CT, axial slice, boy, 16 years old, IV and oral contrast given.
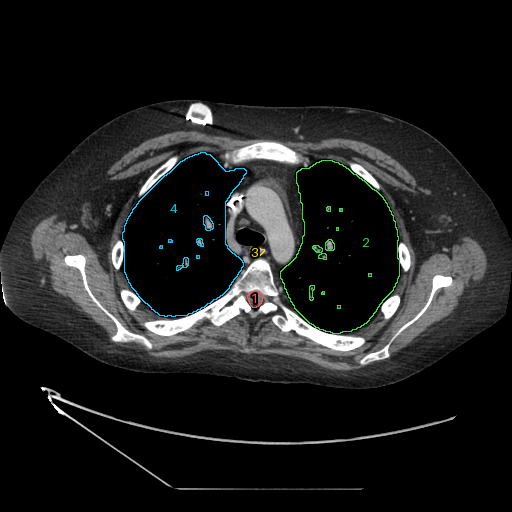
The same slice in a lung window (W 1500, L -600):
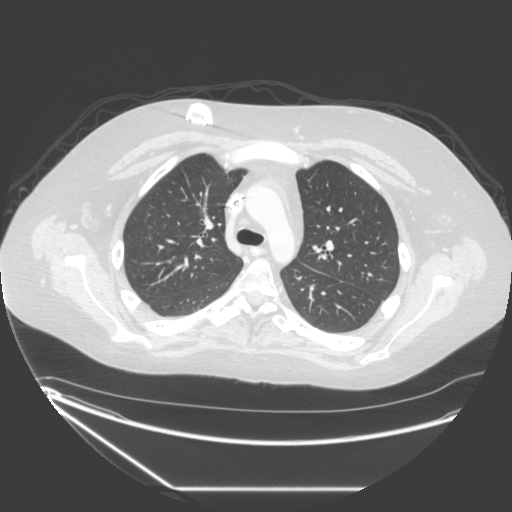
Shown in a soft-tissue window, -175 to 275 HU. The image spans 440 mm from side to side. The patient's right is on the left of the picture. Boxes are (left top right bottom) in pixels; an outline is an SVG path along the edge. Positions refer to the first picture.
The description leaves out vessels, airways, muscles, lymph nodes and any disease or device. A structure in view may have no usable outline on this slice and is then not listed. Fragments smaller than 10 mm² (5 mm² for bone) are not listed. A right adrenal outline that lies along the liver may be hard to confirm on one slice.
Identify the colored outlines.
1: spinal canal
2: left lung
3: esophagus
4: right lung
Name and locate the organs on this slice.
The spinal canal is at outline M252 291H258L262 296L261 303L256 307H252L247 298V295Z. The right lung is at outline M200 152L210 154L226 171L235 168L246 170L225 202V243L242 260L243 266L229 288L204 307L187 315H159L128 282L124 272L122 232L138 201L180 161Z with a hole M205 215L213 224L209 230L203 223Z with a hole M185 257L188 259V264L184 267L182 264Z. Left lung at outline M321 160L342 164L376 190L393 215L398 236L399 276L393 290L366 323L340 333L325 331L309 323L294 308L280 278V271L296 256L304 234L296 172Z with a hole M329 239L334 244L332 250L325 248Z with a hole M314 245L322 250L317 252L312 247Z with a hole M311 285L314 286L311 300L309 298Z. Esophagus at (250 247 264 256). Bones: outline M79 254L86 259L84 270L87 284L92 295L125 329L133 334L143 336L151 344V347H148L142 341L137 339H130L126 341H115L112 339L118 329L116 324L92 300L83 285V280L80 271L73 266L66 265L63 260L67 255Z; outline M119 241L123 245V251L119 267L116 268L112 263L111 252L114 246Z; outline M123 290L130 291L139 299V302L133 310H130L123 302L121 297V292Z; outline M171 158L176 159L171 168L160 176L144 192L140 194V190L153 173Z; outline M258 260L265 261L268 264L271 273L270 277L277 295H268L258 290L249 293L242 292L240 294L244 297L250 310L247 312L243 308H239V312L236 315L219 326L215 325L210 318L204 316L186 330L179 331L172 336L155 334L146 327L145 324L150 321L180 319L202 310L226 295L232 289L242 271Z with a hole M238 294L241 295L231 306H224L234 295Z; outline M258 142L279 143L293 151L297 156L298 161L288 162L258 157H250L240 161H234L233 159L236 155L235 152L236 153L241 148Z; outline M266 302H270L277 307L274 310H270L264 313L259 308Z; outline M283 306L293 312L310 326L322 332L334 335L360 337L362 338L363 343L360 346L347 351L333 350L299 334L294 329H291L287 332L282 331L273 322L272 318L274 316H281L285 319L287 318L286 313L282 307Z; outline M352 164L360 165L371 175L379 187H375L355 172L351 167Z; outline M438 274L449 276L452 279V284L450 286L441 287L436 290L430 304L425 311L393 339L388 347L389 354L386 358L370 361L366 360V363H361L360 361L365 356L377 352L385 347L392 336L405 323L412 320L421 311L429 298L432 287V279L435 275Z; outline M395 295L399 298V304L393 314L386 318L381 308L382 305L385 301Z; outline M400 244H403L407 248L410 255V265L406 270L400 262L398 252Z. The skin surface is at outline M171 100H204L247 106L362 108L393 116L430 134L483 189L510 233V289L501 317L417 373L395 383L364 389L249 381L206 373L132 371L99 361L19 318L2 297L0 247L23 202L76 146L98 128L136 108Z.